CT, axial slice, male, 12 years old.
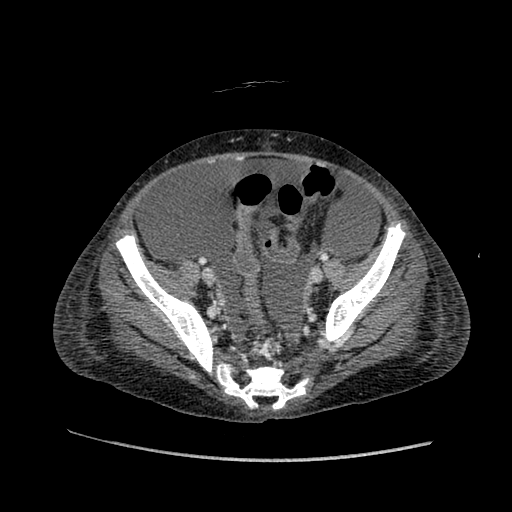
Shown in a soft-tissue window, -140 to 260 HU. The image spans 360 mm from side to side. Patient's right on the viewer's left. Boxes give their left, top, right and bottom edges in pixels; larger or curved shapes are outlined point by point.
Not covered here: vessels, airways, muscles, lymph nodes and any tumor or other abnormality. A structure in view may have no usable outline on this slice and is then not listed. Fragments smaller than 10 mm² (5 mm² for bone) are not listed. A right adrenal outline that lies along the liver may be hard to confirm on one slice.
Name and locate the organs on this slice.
| Organ or tissue | Where |
|---|---|
| Large intestine | left=234, top=172, right=272, bottom=210; outline (313, 163) (323, 164) (329, 168) (336, 183) (336, 192) (332, 197) (319, 195) (305, 214) (297, 233) (299, 256) (290, 263) (273, 261) (265, 255) (260, 246) (256, 232) (256, 219) (263, 217) (274, 222) (279, 229) (277, 241) (286, 247) (286, 227) (283, 216) (276, 208) (276, 188) (287, 182) (298, 186) (300, 177); 23.5 cm² |
| Rectum | outline (239, 210) (247, 211) (250, 214) (251, 249) (259, 263) (257, 275) (259, 300) (270, 327) (270, 331) (266, 333) (256, 333) (252, 330) (248, 319) (247, 302) (242, 295) (244, 278) (237, 271) (234, 262) (237, 215); 10.4 cm² |
| Bones | outline (127, 235) (134, 237) (142, 261) (157, 284) (166, 293) (190, 304) (199, 314) (211, 340) (211, 371) (208, 371) (197, 360) (179, 337) (167, 316) (150, 300) (132, 277) (116, 245) (120, 239); outline (220, 364) (227, 365) (231, 379) (241, 390) (252, 381) (252, 377) (248, 373) (248, 370) (269, 367) (283, 371) (279, 382) (289, 390) (307, 379) (303, 386) (305, 388) (305, 393) (291, 397) (286, 400) (280, 408) (275, 409) (273, 405) (278, 401) (279, 397) (277, 395) (254, 394) (251, 398) (257, 405) (251, 407) (241, 397) (225, 391) (226, 387) (218, 379) (217, 368); outline (397, 224) (400, 225) (404, 235) (383, 285) (341, 336) (334, 340) (328, 339) (325, 335) (326, 318) (332, 303) (340, 295) (350, 290) (369, 271) (383, 247) (388, 229) |
| Skin surface | outline (241, 129) (292, 130) (325, 138) (366, 162) (401, 194) (445, 256) (467, 303) (469, 338) (460, 360) (449, 371) (412, 389) (365, 403) (291, 419) (239, 423) (174, 411) (84, 377) (63, 362) (53, 338) (58, 297) (80, 254) (121, 196) (148, 167) (175, 148) (208, 134) |